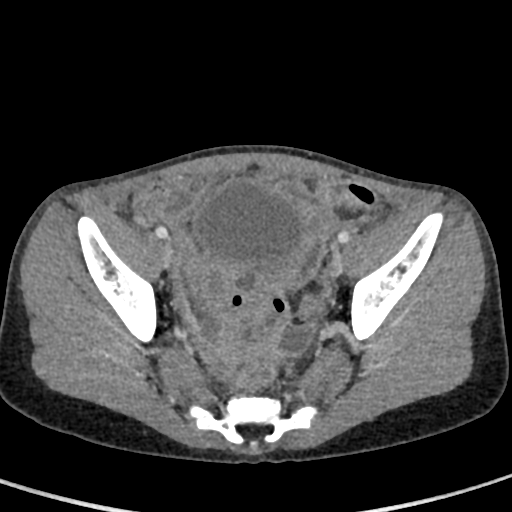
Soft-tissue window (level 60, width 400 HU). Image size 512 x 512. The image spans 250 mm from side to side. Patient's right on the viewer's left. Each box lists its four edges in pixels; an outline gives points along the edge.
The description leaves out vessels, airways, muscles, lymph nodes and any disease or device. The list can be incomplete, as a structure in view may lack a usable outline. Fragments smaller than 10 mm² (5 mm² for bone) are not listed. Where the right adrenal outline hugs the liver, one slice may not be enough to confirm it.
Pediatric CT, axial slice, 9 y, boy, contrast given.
Structures:
Large intestine: outline (152, 181) (160, 181) (165, 183) (170, 188) (172, 195) (169, 204) (160, 220) (155, 225) (144, 228) (135, 224) (133, 220) (132, 198) (138, 188); left=214, top=358, right=228, bottom=371; outline (309, 293) (312, 293) (319, 303) (319, 314) (313, 338) (305, 352) (281, 365) (273, 352) (274, 345) (282, 332) (287, 319) (297, 309) (302, 298); outline (340, 179) (358, 181) (373, 189) (381, 201) (381, 206) (379, 209) (374, 211) (359, 211) (334, 206) (322, 201) (317, 196) (316, 187) (319, 183); 12.3 cm². The small intestine is at outline (230, 170) (242, 173) (226, 178) (208, 190) (197, 203) (190, 221) (195, 245) (218, 264) (240, 267) (267, 265) (285, 260) (300, 248) (303, 224) (297, 207) (280, 188) (255, 177) (256, 172) (302, 178) (312, 199) (327, 215) (326, 244) (320, 270) (290, 295) (290, 310) (271, 348) (248, 354) (236, 367) (222, 355) (210, 362) (203, 360) (180, 317) (171, 270) (174, 247) (164, 221) (174, 197) (171, 185) (174, 180); 37.5 cm². Urinary bladder: outline (243, 177) (272, 186) (295, 208) (300, 222) (300, 238) (293, 253) (264, 263) (232, 264) (211, 258) (197, 243) (192, 221) (200, 203) (222, 183); 17.9 cm². The rectum is at outline (254, 354) (267, 354) (273, 356) (276, 359) (278, 371) (274, 382) (267, 389) (256, 393) (243, 393) (235, 391) (231, 387) (231, 380) (234, 372) (248, 357); 3.5 cm². The bones are at outline (82, 217) (90, 218) (113, 252) (151, 286) (156, 319) (154, 332) (149, 340) (137, 338) (128, 329) (93, 280) (78, 234) (78, 222); outline (241, 397) (268, 398) (277, 401) (279, 411) (276, 415) (280, 420) (289, 419) (298, 410) (308, 406) (313, 408) (315, 412) (309, 421) (309, 427) (286, 430) (272, 442) (267, 441) (265, 438) (274, 432) (275, 426) (272, 423) (268, 421) (238, 422) (234, 425) (234, 428) (242, 439) (240, 443) (231, 442) (220, 431) (200, 429) (197, 426) (197, 419) (190, 412) (196, 406) (208, 412) (215, 420) (223, 420) (228, 414) (228, 403) (234, 398) (239, 399); outline (434, 213) (441, 214) (442, 220) (421, 271) (374, 332) (366, 338) (358, 339) (353, 331) (351, 317) (355, 285) (388, 262) (406, 244) (423, 220). The skin surface is at outline (249, 144) (306, 149) (390, 176) (442, 185) (457, 191) (472, 204) (487, 230) (495, 253) (503, 314) (510, 338) (510, 384) (490, 410) (449, 431) (364, 453) (305, 462) (218, 464) (144, 455) (97, 445) (48, 429) (1, 403) (1, 292) (16, 242) (41, 202) (57, 189) (75, 182) (125, 172) (205, 148).